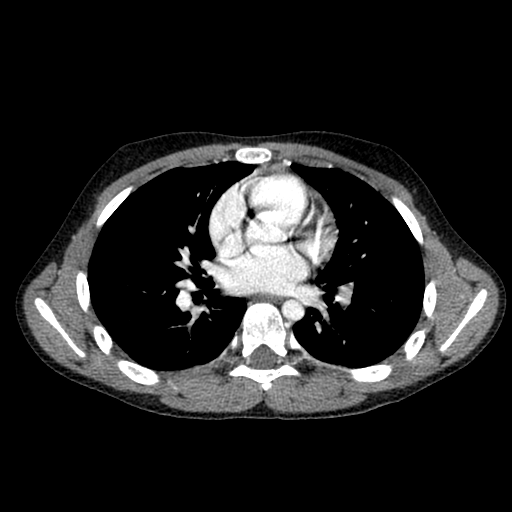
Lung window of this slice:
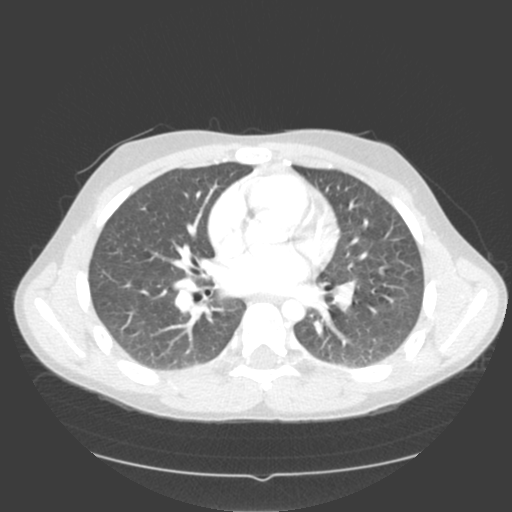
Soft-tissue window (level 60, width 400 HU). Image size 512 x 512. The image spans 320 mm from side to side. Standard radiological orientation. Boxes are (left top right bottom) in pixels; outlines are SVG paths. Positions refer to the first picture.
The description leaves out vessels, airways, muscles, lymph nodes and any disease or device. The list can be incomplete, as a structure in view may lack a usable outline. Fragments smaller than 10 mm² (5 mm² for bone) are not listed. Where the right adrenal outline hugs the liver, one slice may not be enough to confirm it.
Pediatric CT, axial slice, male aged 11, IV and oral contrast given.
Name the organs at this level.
Right lung, heart, spinal canal, esophagus and left lung.
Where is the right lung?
Outline M222 162L246 164L252 169L226 187L211 206L207 217V236L213 255L193 258L187 244L175 247L180 256L171 262L185 276L173 283L177 291L173 303L189 318L185 323L170 325L166 329L184 328L191 341L192 327L203 314L211 322L212 312L224 309L211 304L214 293L219 300L238 298L245 308L231 338L213 358L182 367L146 365L135 359L112 336L94 308L88 280L94 247L108 219L144 185L176 168H200Z with a hole M200 210L202 215L192 236L187 225L195 220Z; (197 278 210 285); 76.8 cm².
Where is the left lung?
Outline M295 166L340 170L365 183L393 207L415 241L423 269L419 314L401 343L375 361L364 365L326 361L312 354L296 337L294 325L309 310H314L320 316L313 322L315 331L321 335L325 324L345 345L347 339L332 323L325 297L329 295L330 303L345 312L352 303L356 281L352 279L329 290L325 289L326 281H317L334 254L340 228L326 198Z; 59.7 cm².
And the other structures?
- Heart: outline M265 167H279L293 173L324 200L335 222V244L329 257L289 295L256 290L245 296H229L221 290L216 276L210 216L216 202L229 187L254 170Z; 49.7 cm²
- Spinal canal: (251 347 275 368)
- Esophagus: (252 293 282 304); 1.0 cm²
- Bones: outline M37 298L42 300L51 310L57 322L68 335V337L83 352V356H80L69 345L63 336L43 317L35 303V300Z; (76 272 89 310); (94 326 111 353); outline M127 188L131 189L125 198L109 216L101 224L98 225L97 220L102 210L114 197Z; outline M120 361L131 362L151 370L156 375L157 381L152 384H144L134 381L120 369L118 366V363Z; outline M240 365H244L250 369L260 370H276L284 365H288L293 368L297 373L290 375L284 374L278 376L270 382V387L264 389L261 386L260 382L250 377L244 375L234 376L230 374L234 369Z; (236 148 270 162); (242 303 286 356); (289 335 299 347); (351 365 390 382); outline M394 198L398 199L413 214L421 231V242L415 237L404 218L397 209L393 201Z; (405 330 424 359); (423 282 436 316); outline M483 289L486 292V296L482 306L468 320L452 342L442 351L440 349L441 346L462 321L474 298Z
- Skin surface: outline M301 130L347 134L394 151L419 176L458 235L498 275L506 293L503 317L489 342L466 365L404 399L355 415L325 419H188L139 409L80 385L53 370L36 354L24 337L16 316L18 289L85 185L118 149L146 138L184 131L266 136Z